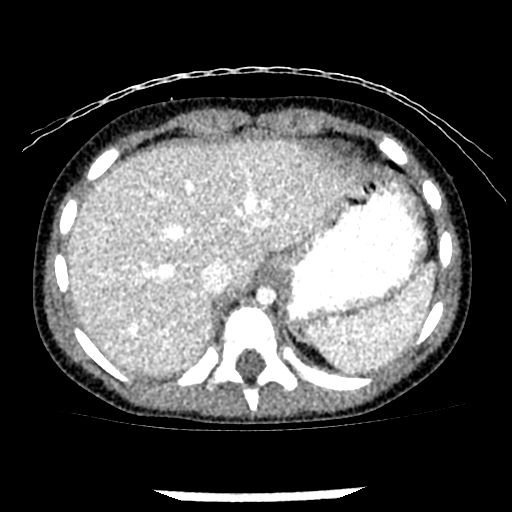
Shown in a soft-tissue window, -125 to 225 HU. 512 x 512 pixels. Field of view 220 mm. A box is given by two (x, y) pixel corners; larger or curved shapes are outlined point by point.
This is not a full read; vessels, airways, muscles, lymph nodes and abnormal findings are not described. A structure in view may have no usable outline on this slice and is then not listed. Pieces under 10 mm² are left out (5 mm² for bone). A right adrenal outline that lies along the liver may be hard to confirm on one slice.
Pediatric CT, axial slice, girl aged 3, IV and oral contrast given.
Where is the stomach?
Outline (377, 172) (390, 172) (407, 180) (421, 202) (427, 222) (423, 258) (406, 282) (389, 297) (357, 311) (294, 325) (285, 301) (294, 248) (326, 218) (355, 182).
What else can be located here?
- Esophagus: outline (278, 253) (285, 254) (290, 259) (289, 268) (285, 277) (282, 280) (275, 280) (271, 278) (266, 273) (263, 267) (265, 260) (269, 256)
- Liver: outline (262, 138) (303, 143) (358, 175) (307, 233) (287, 249) (270, 251) (263, 257) (251, 283) (222, 291) (213, 300) (207, 346) (185, 371) (162, 379) (145, 379) (125, 373) (88, 335) (74, 302) (67, 250) (85, 196) (117, 165) (151, 148)
- Spleen: outline (431, 260) (436, 266) (435, 284) (421, 326) (410, 345) (389, 363) (371, 371) (344, 373) (328, 361) (303, 333) (302, 327) (307, 324) (360, 312) (385, 302) (401, 291)
- Left adrenal gland: outline (284, 318) (288, 318) (292, 328) (305, 340) (306, 343) (297, 340) (293, 336) (286, 325)
- Skeleton: (54, 255)-(68, 291); (60, 200)-(76, 233); outline (76, 329) (83, 332) (99, 352) (126, 378) (124, 381) (109, 373) (86, 353) (76, 337); (88, 149)-(117, 179); outline (210, 347) (212, 347) (217, 353) (217, 362) (209, 371) (205, 378) (198, 383) (181, 385) (178, 381) (191, 367) (194, 366) (202, 358); outline (241, 308) (259, 310) (270, 321) (276, 354) (295, 378) (297, 383) (294, 388) (286, 389) (280, 383) (272, 380) (260, 384) (258, 377) (265, 368) (266, 362) (253, 347) (244, 348) (235, 359) (235, 369) (241, 377) (240, 381) (214, 381) (215, 372) (223, 359) (226, 323) (232, 313); (244, 389)-(257, 409); outline (285, 348) (290, 348) (293, 354) (304, 365) (311, 368) (315, 368) (328, 374) (334, 374) (348, 378) (363, 378) (368, 379) (369, 381) (365, 385) (351, 390) (338, 390) (322, 387) (305, 379) (301, 375) (300, 372) (284, 357); (380, 138)-(406, 163); (418, 302)-(442, 342); (423, 180)-(441, 208); (440, 232)-(452, 265)
- Outer skin contour: outline (207, 95) (320, 95) (365, 104) (410, 130) (451, 177) (465, 213) (471, 248) (471, 291) (465, 322) (444, 360) (418, 384) (386, 405) (344, 419) (273, 425) (205, 424) (141, 417) (117, 409) (81, 387) (57, 365) (46, 349) (34, 315) (33, 263) (40, 217) (58, 175) (84, 143) (119, 114) (159, 100)